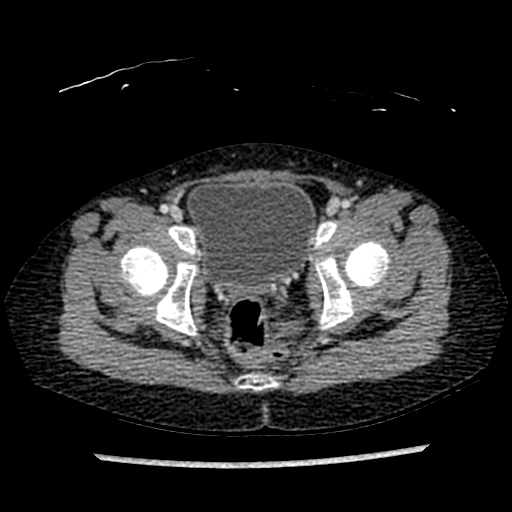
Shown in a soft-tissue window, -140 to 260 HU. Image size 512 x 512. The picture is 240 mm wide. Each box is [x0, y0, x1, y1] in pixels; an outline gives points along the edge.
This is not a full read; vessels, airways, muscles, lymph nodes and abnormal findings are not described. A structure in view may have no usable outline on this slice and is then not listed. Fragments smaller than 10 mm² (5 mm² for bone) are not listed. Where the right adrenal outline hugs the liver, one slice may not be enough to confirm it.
Axial CT, female, 5 years old, with intravenous and oral contrast.
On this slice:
- Urinary bladder: outline 226,181 290,183 307,195 314,209 314,229 309,249 298,266 254,285 221,284 208,277 202,247 189,214 189,198 192,191 204,183
- Rectum: outline 244,296 256,298 265,307 273,331 284,351 278,363 247,369 238,366 231,359 225,341 225,319 233,304
- Right femoral head: outline 137,248 151,250 162,260 165,266 166,276 163,283 155,291 144,295 133,288 125,277 122,269 122,262 125,255 131,250
- Left femoral head: outline 366,243 375,243 379,245 385,252 388,261 384,275 373,284 365,284 355,281 346,273 346,262 350,252 356,246
- Other bones: outline 179,263 192,264 197,270 192,278 188,296 189,312 195,327 194,335 174,329 156,319 158,303 174,284 178,273 177,265; outline 174,226 189,228 193,232 193,245 195,247 194,253 191,254 188,251 185,251 180,248 175,240 168,233 169,229; outline 245,376 272,377 277,382 277,385 274,387 264,387 252,391 249,388 239,387 237,384 240,379; [316, 222, 335, 246]; outline 330,257 335,261 335,266 339,277 344,282 345,288 350,294 350,307 353,312 344,320 332,326 323,328 320,320 324,311 324,291 316,265
- Skin surface: outline 250,142 308,148 389,174 423,192 466,226 491,258 506,298 498,334 483,367 463,383 399,413 359,425 309,433 269,429 237,433 185,431 115,415 41,386 30,374 19,351 5,298 16,274 45,236 84,203 116,184 205,150